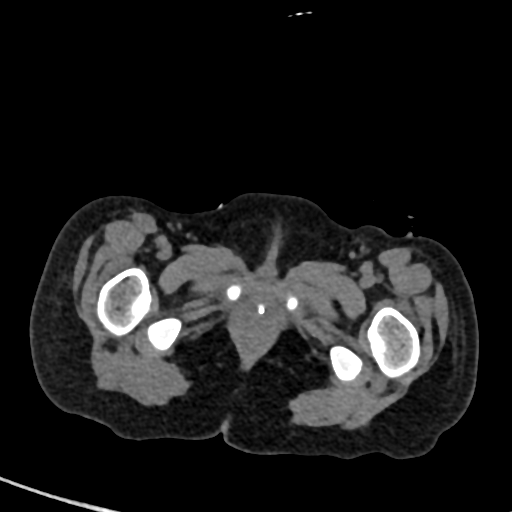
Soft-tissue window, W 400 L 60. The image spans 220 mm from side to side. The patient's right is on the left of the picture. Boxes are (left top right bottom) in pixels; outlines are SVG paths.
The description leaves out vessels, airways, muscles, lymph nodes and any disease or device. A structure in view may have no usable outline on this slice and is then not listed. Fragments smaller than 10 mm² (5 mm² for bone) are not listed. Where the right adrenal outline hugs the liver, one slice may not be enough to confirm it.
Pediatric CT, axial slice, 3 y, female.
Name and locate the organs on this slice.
| Label | Position |
|---|---|
| Rectum | (243 328 261 349) |
| Right proximal femur | outline M131 267L139 268L145 273L149 282L152 304L130 332L124 335H116L110 332L98 318V295L100 289L108 280Z |
| Left proximal femur | outline M383 307H392L398 310L415 327L419 338L420 354L418 362L410 370L397 377H390L381 370L368 346L366 337L370 322Z |
| Other bones | (148 318 180 349); (227 286 240 299); (288 299 296 307); (330 346 361 380) |
| Outer skin contour | outline M249 193L303 198L346 224L431 239L455 258L468 282L475 305L479 338L477 376L463 414L426 452L410 458L370 455L344 459L253 454L213 439L135 440L61 409L46 395L32 362L30 314L48 254L62 227L74 213L86 204L107 196H134L174 210L197 211Z |